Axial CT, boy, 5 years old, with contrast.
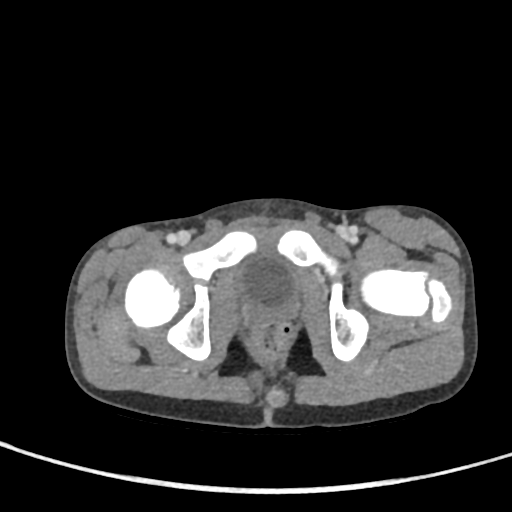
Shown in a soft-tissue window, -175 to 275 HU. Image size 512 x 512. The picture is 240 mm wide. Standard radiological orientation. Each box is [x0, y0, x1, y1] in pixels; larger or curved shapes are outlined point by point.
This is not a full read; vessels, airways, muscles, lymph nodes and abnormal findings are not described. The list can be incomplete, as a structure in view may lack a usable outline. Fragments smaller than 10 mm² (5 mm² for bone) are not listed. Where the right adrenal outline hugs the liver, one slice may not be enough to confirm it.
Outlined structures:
The urinary bladder is at outline 257,254 271,254 280,258 290,265 297,275 297,292 291,302 280,309 269,309 248,301 240,293 236,285 238,267 245,260. The rectum is at outline 282,321 293,322 295,324 295,333 281,361 278,364 273,365 263,359 252,345 250,340 250,329 256,323. Right proximal femur at outline 146,268 158,268 164,271 177,284 180,291 180,303 177,311 169,321 156,327 139,327 135,325 124,308 125,291 129,280. Left proximal femur: outline 388,268 425,272 439,279 451,300 447,316 436,321 429,307 421,315 395,315 369,306 361,295 362,281 370,272. Other bones at outline 198,284 206,288 209,302 209,353 203,359 193,359 189,357 172,345 168,340 169,330 193,307 196,300 195,287; outline 231,232 246,232 250,234 255,240 254,249 236,263 226,267 217,268 207,279 201,279 191,275 184,264 185,256 211,247; outline 291,230 300,230 307,233 319,248 335,263 335,271 333,273 329,272 324,265 319,262 310,265 299,265 280,252 278,249 280,239 284,234; outline 335,284 341,286 341,300 343,305 347,309 355,310 361,314 367,323 367,334 362,346 353,358 346,361 338,358 332,349 330,333 330,299 332,288. The outer skin contour is at outline 254,198 288,198 333,208 409,205 433,212 446,221 468,252 474,280 477,351 473,368 463,386 447,399 403,417 350,429 252,429 191,423 121,409 88,394 72,375 64,342 70,281 88,249 106,235 127,226 188,216 222,204.